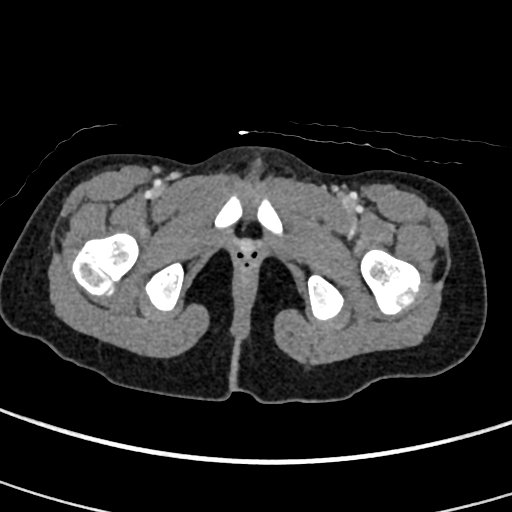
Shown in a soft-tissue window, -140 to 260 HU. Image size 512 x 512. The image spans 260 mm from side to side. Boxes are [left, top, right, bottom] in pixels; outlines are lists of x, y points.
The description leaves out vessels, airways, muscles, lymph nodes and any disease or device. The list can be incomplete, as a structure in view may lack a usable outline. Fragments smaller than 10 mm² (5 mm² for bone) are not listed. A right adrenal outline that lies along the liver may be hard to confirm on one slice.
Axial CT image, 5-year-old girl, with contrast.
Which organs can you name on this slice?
Rectum, right proximal femur and left proximal femur.
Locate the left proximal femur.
Outline 373,249 383,250 397,259 410,263 419,275 420,291 417,298 411,305 398,313 385,314 381,311 372,290 362,276 360,270 362,259 368,251.
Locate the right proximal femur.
Outline 118,233 129,234 135,239 139,249 137,259 117,282 115,290 110,296 89,293 76,281 72,273 72,265 87,241 106,238.
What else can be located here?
Rectum: [237, 268, 254, 284]
Other bones: outline 175,263 178,263 183,271 183,279 179,294 174,306 170,310 161,310 152,303 145,288 153,276; outline 233,196 239,201 241,207 241,215 229,225 224,227 218,227 215,224 215,219 222,208; outline 265,199 269,202 281,222 282,229 280,233 275,233 268,229 258,219 258,209; outline 313,275 321,277 333,286 343,299 340,310 334,316 324,320 317,318 313,314 310,303 308,280
Skin surface: outline 246,144 280,148 328,172 400,170 426,176 448,189 471,221 485,272 486,317 481,335 470,353 439,374 382,381 339,401 267,404 241,395 202,401 116,385 66,361 43,344 1,323 1,262 41,198 67,170 84,160 106,154 147,154 196,161